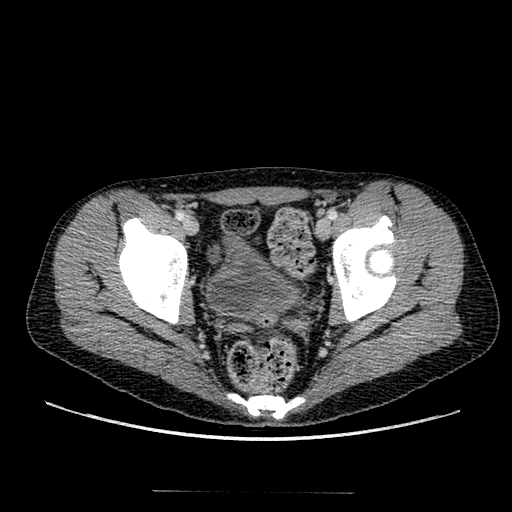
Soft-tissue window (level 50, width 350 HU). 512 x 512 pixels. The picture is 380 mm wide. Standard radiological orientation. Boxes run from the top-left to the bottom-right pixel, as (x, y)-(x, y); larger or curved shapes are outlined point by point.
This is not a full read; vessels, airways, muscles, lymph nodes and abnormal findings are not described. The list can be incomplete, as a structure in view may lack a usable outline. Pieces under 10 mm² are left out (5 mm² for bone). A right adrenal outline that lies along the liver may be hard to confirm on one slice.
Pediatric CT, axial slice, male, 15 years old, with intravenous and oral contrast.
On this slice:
[{"structure": "small bowel", "location": ["(205, 241)-(222, 263)", "(219, 208)-(261, 235)", "(252, 234)-(263, 244)"]},
{"structure": "large bowel", "location": ["(250, 314)-(277, 327)", "outline (282, 206) (299, 208) (310, 219) (309, 229) (312, 242) (317, 249) (316, 257) (319, 265) (315, 274) (308, 279) (294, 278) (279, 269) (274, 264) (268, 249) (268, 224)"]},
{"structure": "bladder", "location": ["outline (223, 234) (246, 243) (282, 275) (297, 284) (303, 291) (298, 302) (286, 310) (249, 313) (228, 312) (212, 307) (206, 300) (205, 291) (211, 275) (226, 256) (221, 242)"]},
{"structure": "rectum", "location": ["outline (263, 330) (279, 332) (293, 338) (298, 352) (295, 377) (291, 385) (281, 393) (247, 394) (236, 391) (232, 387) (227, 371) (228, 352) (237, 342)"]},
{"structure": "head of the left femur", "location": ["(368, 249)-(395, 273)"]},
{"structure": "remaining bones", "location": ["outline (133, 218) (137, 218) (151, 233) (170, 236) (184, 247) (187, 258) (186, 273) (180, 294) (178, 320) (175, 323) (141, 308) (133, 300) (123, 281) (119, 268) (119, 257) (125, 247) (123, 228) (124, 224)", "outline (229, 394) (236, 394) (245, 401) (247, 401) (251, 397) (261, 395) (278, 396) (282, 398) (286, 404) (291, 402) (295, 398) (301, 398) (303, 399) (303, 401) (295, 407) (289, 409) (281, 418) (276, 418) (272, 415) (275, 411) (274, 409) (259, 408) (259, 413) (257, 415) (251, 414) (248, 411) (247, 407) (242, 403) (238, 403) (230, 397) (228, 397)", "outline (382, 216) (387, 217) (391, 223) (387, 227) (393, 235) (393, 241) (369, 248) (363, 262) (369, 274) (379, 278) (393, 276) (396, 279) (395, 285) (383, 305) (350, 321) (344, 313) (335, 271) (334, 242) (349, 229) (370, 228)"]},
{"structure": "body surface (skin)", "location": ["outline (264, 166) (311, 168) (331, 173) (390, 174) (415, 180) (444, 195) (465, 219) (495, 293) (499, 325) (491, 346) (461, 370) (381, 407) (306, 431) (253, 433) (196, 421) (144, 403) (49, 355) (34, 342) (26, 323) (28, 299) (50, 234) (71, 206) (117, 182)"]}]